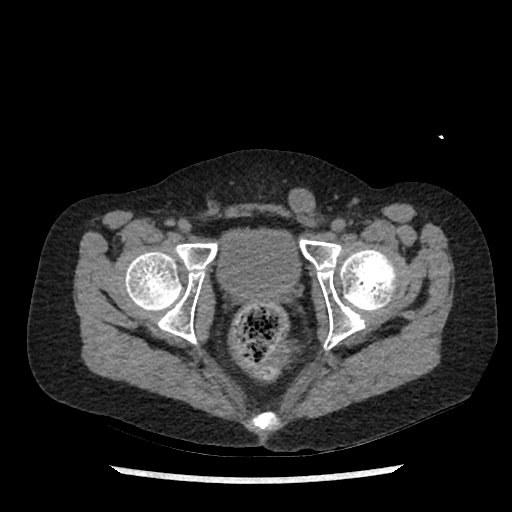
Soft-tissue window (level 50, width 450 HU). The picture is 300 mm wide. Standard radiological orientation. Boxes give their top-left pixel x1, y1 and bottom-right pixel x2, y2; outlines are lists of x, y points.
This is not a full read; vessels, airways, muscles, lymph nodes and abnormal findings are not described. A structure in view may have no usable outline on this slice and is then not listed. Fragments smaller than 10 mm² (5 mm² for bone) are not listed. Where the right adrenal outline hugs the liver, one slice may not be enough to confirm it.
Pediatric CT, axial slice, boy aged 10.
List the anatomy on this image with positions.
- Bladder: outline [231, 229, 288, 231, 295, 242, 301, 263, 300, 275, 295, 285, 282, 295, 270, 298, 242, 298, 229, 294, 217, 281, 216, 268, 220, 255, 220, 236]; area 18.0 cm²
- Rectum: outline [251, 301, 270, 301, 280, 305, 289, 318, 287, 336, 297, 340, 301, 346, 298, 357, 286, 365, 275, 380, 268, 383, 258, 381, 244, 372, 232, 359, 228, 350, 227, 340, 232, 319, 244, 304]; area 15.1 cm²
- Gonad: x1=288 y1=188 x2=314 y2=213; area 1.9 cm²
- Head of the right femur: x1=126 y1=253 x2=180 y2=310; area 8.4 cm²
- Head of the left femur: outline [362, 251, 374, 251, 386, 256, 393, 264, 396, 273, 396, 285, 388, 300, 382, 306, 373, 309, 365, 309, 355, 305, 343, 293, 342, 267, 353, 255]; area 9.0 cm²
- Remaining bones: outline [182, 244, 213, 244, 216, 247, 213, 258, 202, 270, 203, 278, 193, 310, 193, 333, 195, 338, 193, 341, 167, 331, 159, 324, 161, 319, 182, 299, 188, 286, 190, 270, 177, 251, 177, 248]; x1=255 y1=412 x2=274 y2=427; outline [303, 240, 326, 242, 339, 247, 339, 252, 332, 268, 333, 287, 340, 301, 355, 312, 363, 322, 363, 326, 360, 329, 329, 347, 326, 345, 330, 330, 328, 308, 318, 278, 318, 270, 301, 249, 300, 244]
- Body surface (skin): outline [253, 149, 284, 150, 313, 156, 374, 186, 405, 181, 432, 184, 448, 191, 466, 206, 483, 233, 491, 259, 497, 331, 483, 371, 463, 401, 404, 429, 360, 445, 336, 451, 277, 452, 212, 447, 171, 439, 70, 407, 43, 390, 30, 367, 26, 331, 40, 255, 57, 218, 84, 198, 143, 188, 198, 162]